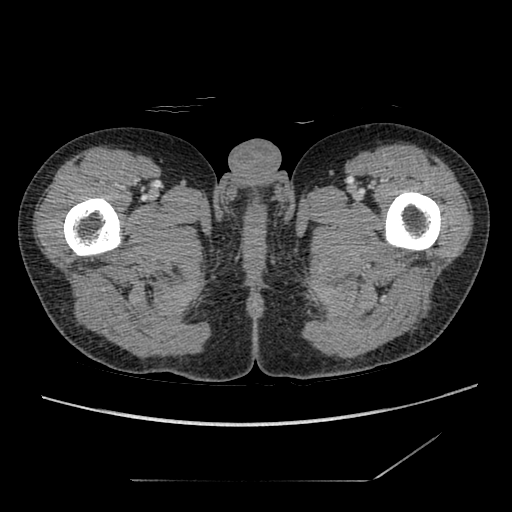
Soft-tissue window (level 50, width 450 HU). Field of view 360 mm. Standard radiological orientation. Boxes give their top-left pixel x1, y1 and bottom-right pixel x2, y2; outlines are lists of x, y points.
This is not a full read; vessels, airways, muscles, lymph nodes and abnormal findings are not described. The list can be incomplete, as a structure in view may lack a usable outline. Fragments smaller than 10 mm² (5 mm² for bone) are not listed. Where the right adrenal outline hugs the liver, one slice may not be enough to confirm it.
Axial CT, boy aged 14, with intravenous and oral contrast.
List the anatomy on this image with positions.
The right proximal femur is at outline [95, 198, 104, 199, 114, 210, 118, 219, 121, 244, 107, 251, 79, 255, 65, 239, 64, 221, 67, 213, 74, 205]. The left proximal femur is at outline [405, 192, 415, 192, 426, 196, 433, 200, 439, 208, 437, 237, 432, 244, 423, 249, 401, 247, 389, 243, 387, 240, 386, 222, 389, 208, 393, 201]. The outer skin contour is at outline [378, 122, 416, 128, 448, 145, 474, 171, 487, 199, 489, 232, 477, 275, 451, 321, 435, 341, 420, 352, 362, 373, 316, 379, 274, 377, 257, 369, 237, 379, 221, 382, 193, 381, 161, 372, 125, 373, 82, 354, 60, 333, 42, 306, 20, 252, 18, 216, 24, 193, 37, 171, 68, 142, 110, 128, 155, 130, 189, 143, 215, 170, 221, 172, 238, 145, 248, 140, 266, 140, 276, 147, 284, 166, 292, 168, 309, 148, 323, 138, 347, 128].